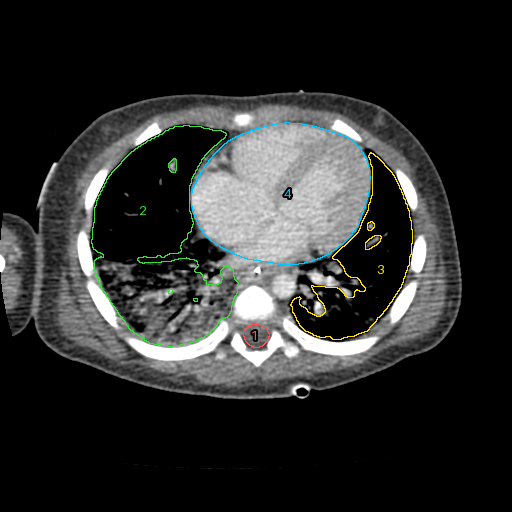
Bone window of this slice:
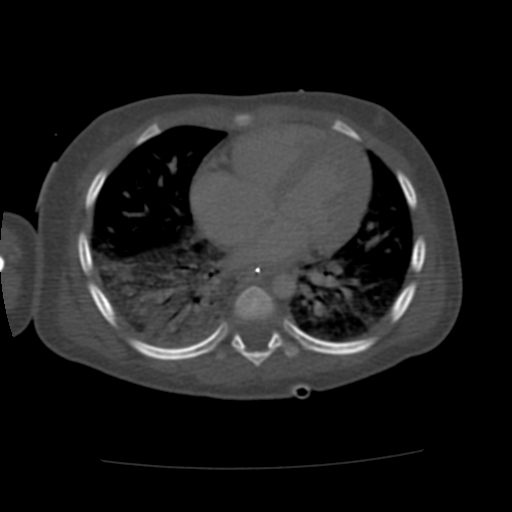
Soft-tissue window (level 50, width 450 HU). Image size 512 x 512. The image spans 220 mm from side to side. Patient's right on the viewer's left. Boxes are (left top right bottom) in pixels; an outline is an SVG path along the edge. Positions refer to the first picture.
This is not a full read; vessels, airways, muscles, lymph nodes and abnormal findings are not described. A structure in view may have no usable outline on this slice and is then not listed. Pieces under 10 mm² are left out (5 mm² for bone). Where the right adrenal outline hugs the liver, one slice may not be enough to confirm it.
Axial CT image, 2-year-old male, with intravenous and oral contrast.
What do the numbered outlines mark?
1: spinal canal
2: right lung
3: left lung
4: heart
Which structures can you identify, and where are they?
| Label | Position |
|---|---|
| Spinal canal | (243 323 269 347) |
| Right lung | outline M183 125L221 130L226 135L204 156L191 179L189 210L193 224L181 243V251L164 257L137 259L143 263L186 257L194 259L198 264L194 270L202 274L207 285L219 283L222 278L220 270L228 266L238 284L229 315L207 335L193 342L167 346L144 340L130 330L118 314L95 274L94 260L103 255L93 249L91 239L96 200L111 172L147 140L169 128Z |
| Left lung | outline M370 152L392 172L407 204L412 229L409 265L401 287L367 331L341 339L319 337L299 325L290 304L299 296V303L319 316L325 309L311 285L337 287L348 297H352L356 289H365L356 277L348 276L332 256L358 231L368 209L372 194Z |
| Heart | outline M284 122L316 126L351 139L363 152L370 176L365 206L352 234L330 253L298 264L247 259L220 247L202 232L191 206V192L196 179L224 143L250 130Z |
| Esophagus | (249 264 269 282) |
| Skeleton | (77 231 92 275); (85 169 107 210); outline M91 280L102 291L111 304L115 313L117 327L113 326L101 314L92 299L87 287L88 282Z; outline M223 321L226 322L228 326V331L224 337L212 350L194 358L182 360H159L148 357L139 352L128 341L129 338H134L148 344L161 347L171 348L186 346L197 343L206 338Z; (135 123 160 144); outline M274 331L279 334L285 344L293 346L297 349L295 355L288 356L285 353V348L283 346H279L257 366L237 351L231 344L234 335L237 333L240 336L247 351H264L268 348L267 344Z; (235 114 251 125); (235 286 273 319); outline M284 318H287L304 333L314 338L329 342H347L371 337H375L376 339L367 349L358 353L343 356L320 353L304 348L284 328Z; (332 120 361 140); (390 282 416 322); (397 170 417 208); (411 236 426 272) |
| Outer skin contour | outline M295 91L340 94L375 104L400 121L431 159L449 203L461 274L457 314L439 342L381 371L335 387L278 398L230 399L165 391L116 377L57 353L34 333L10 319L1 304V220L24 216L34 209L50 169L92 122L116 108L162 96H244Z |